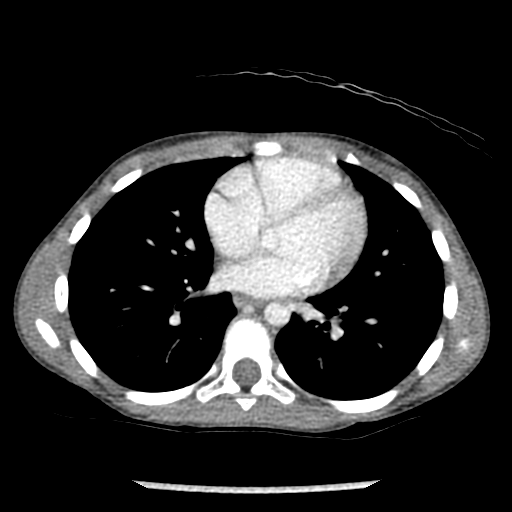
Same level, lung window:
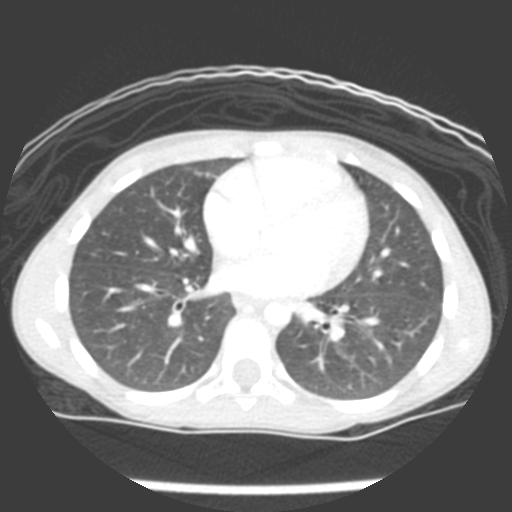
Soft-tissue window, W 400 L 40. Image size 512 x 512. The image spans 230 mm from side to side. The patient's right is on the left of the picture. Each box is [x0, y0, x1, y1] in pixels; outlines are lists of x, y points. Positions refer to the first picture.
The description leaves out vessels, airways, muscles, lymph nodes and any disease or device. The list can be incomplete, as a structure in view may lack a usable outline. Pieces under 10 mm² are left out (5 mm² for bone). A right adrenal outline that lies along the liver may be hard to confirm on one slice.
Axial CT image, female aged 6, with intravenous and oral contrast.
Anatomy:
Spinal canal: outline 244,359 252,360 257,365 259,370 258,379 251,386 241,386 236,383 233,378 234,366
Right lung: outline 216,158 236,158 238,161 214,177 203,200 203,223 213,252 211,272 207,282 196,289 186,277 182,280 186,295 173,303 167,324 175,328 182,323 182,311 176,308 179,302 184,305 187,300 224,293 229,295 235,314 223,330 217,354 198,379 163,391 129,387 111,377 94,360 72,322 68,278 76,246 101,210 119,192 143,176 173,164 with a hole 190,235 196,242 197,253 183,246 183,241 with a hole 154,282 156,290 153,293 144,292 136,286 with a hole 177,337 181,339 166,364 163,357; 52.8 cm²
Left lung: outline 343,164 357,166 376,176 415,209 429,233 443,275 439,324 418,361 388,389 357,399 325,397 305,389 290,376 276,351 276,338 294,315 304,324 313,322 315,328 326,324 322,331 333,342 344,335 344,315 349,307 345,303 335,306 336,313 327,315 311,301 338,285 353,270 370,231 364,194 with a hole 372,315 378,318 374,326 359,323; 40.9 cm²
Heart: outline 261,159 297,160 339,174 364,204 366,239 363,249 340,279 317,294 254,295 237,290 224,274 206,226 206,196 225,172 237,165; 36.5 cm²
Esophagus: [234, 292, 261, 313]
Bones: [36, 319, 59, 347]; [54, 276, 67, 310]; [69, 214, 89, 242]; [71, 340, 95, 375]; [112, 169, 140, 191]; outline 186,387 190,387 190,392 187,395 167,404 148,405 135,402 129,397 130,392 159,393 170,392; outline 239,320 252,321 265,330 269,341 268,355 272,362 271,375 294,395 290,402 284,403 271,395 255,394 252,391 252,387 261,378 261,370 259,364 247,356 237,360 232,367 231,377 239,387 236,392 218,393 204,402 198,399 197,392 217,379 222,372 222,361 226,352 225,340 229,331; [237, 398, 255, 410]; [255, 142, 281, 155]; [277, 365, 289, 379]; outline 390,391 393,391 394,395 385,405 375,410 367,412 345,412 342,411 335,403 352,400 365,400 374,398; [347, 154, 356, 163]; [394, 183, 420, 206]; [418, 339, 442, 374]; [432, 231, 449, 260]; [443, 285, 458, 318]
Skin surface: outline 210,130 337,134 377,148 414,172 450,217 483,283 490,329 484,353 475,367 441,395 398,415 324,433 288,435 243,428 148,424 112,409 40,364 22,343 13,315 19,278 37,246 97,177 118,158 160,138